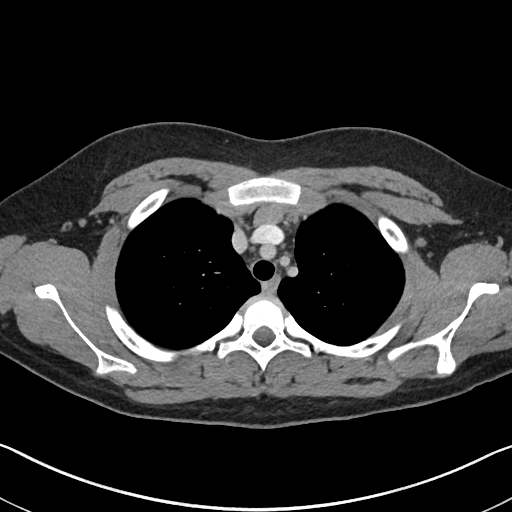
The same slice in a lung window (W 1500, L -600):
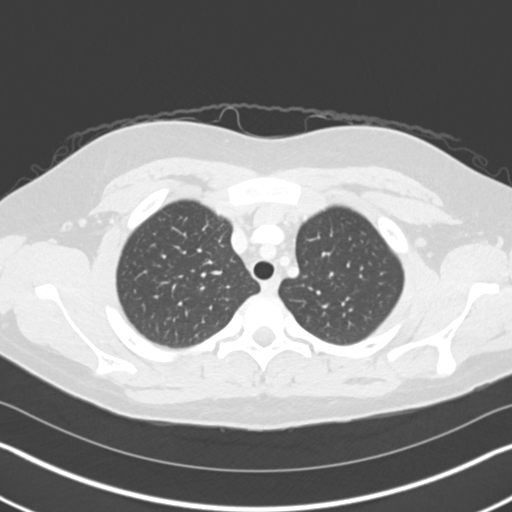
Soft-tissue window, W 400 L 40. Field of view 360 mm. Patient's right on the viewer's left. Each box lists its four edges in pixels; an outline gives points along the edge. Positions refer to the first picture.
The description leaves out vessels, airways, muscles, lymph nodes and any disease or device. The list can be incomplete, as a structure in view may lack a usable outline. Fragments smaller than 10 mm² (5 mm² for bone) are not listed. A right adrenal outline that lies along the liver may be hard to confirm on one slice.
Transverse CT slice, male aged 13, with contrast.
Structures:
[{"structure": "spinal canal", "location": ["left=255, top=326, right=274, bottom=344"]},
{"structure": "right lung", "location": ["outline (183, 199) (196, 200) (231, 223) (231, 247) (259, 285) (259, 290) (249, 296) (217, 332) (194, 345) (174, 348) (147, 339) (128, 320) (118, 299) (116, 268) (122, 248) (134, 230) (163, 206)"], "area": "about 73.7 cm² on this slice"},
{"structure": "left lung", "location": ["outline (335, 204) (364, 216) (399, 259) (403, 269) (403, 288) (389, 314) (364, 339) (348, 345) (325, 341) (307, 331) (278, 294) (280, 283) (300, 272) (296, 260) (296, 235) (300, 225)"], "area": "about 60.1 cm² on this slice"},
{"structure": "thymus", "location": ["left=253, top=205, right=283, bottom=227"], "area": "about 2.5 cm² on this slice"},
{"structure": "esophagus", "location": ["outline (275, 274) (278, 274) (280, 276) (276, 289) (271, 292) (264, 290) (261, 286) (261, 282) (267, 282)"], "area": "about 1.1 cm² on this slice"},
{"structure": "skeleton", "location": ["outline (46, 284) (51, 284) (56, 289) (59, 300) (69, 318) (95, 347) (114, 358) (123, 360) (131, 364) (135, 371) (131, 372) (125, 369) (112, 369) (106, 372) (98, 372) (97, 369) (99, 361) (97, 354) (73, 328) (66, 318) (60, 305) (51, 298) (41, 298) (35, 292) (35, 289) (38, 286)", "outline (107, 307) (115, 311) (139, 337) (151, 346) (160, 351) (171, 353) (172, 355) (170, 359) (166, 361) (150, 359) (136, 353) (129, 348) (120, 339) (111, 326) (106, 311)", "outline (163, 189) (167, 191) (159, 206) (134, 226) (130, 226) (129, 220) (134, 210) (150, 195)", "outline (260, 300) (267, 300) (277, 306) (284, 320) (291, 316) (301, 329) (321, 342) (336, 347) (350, 347) (398, 327) (383, 346) (369, 355) (354, 357) (316, 348) (308, 339) (291, 334) (284, 326) (284, 335) (292, 342) (306, 346) (309, 355) (293, 349) (283, 349) (271, 357) (263, 369) (256, 359) (243, 349) (235, 349) (222, 357) (219, 356) (221, 344) (234, 342) (242, 335) (244, 332) (242, 322) (233, 334) (216, 340) (212, 349) (197, 349) (222, 331) (236, 314) (243, 319) (247, 309) with a hole (261, 325) (267, 325) (276, 335) (272, 343) (265, 348) (251, 338) (254, 330)", "left=228, top=178, right=299, bottom=205", "outline (381, 218) (385, 218) (391, 221) (400, 230) (407, 246) (404, 251) (396, 250) (393, 248) (384, 237) (379, 228) (379, 221)", "outline (476, 283) (496, 284) (498, 286) (498, 290) (495, 293) (480, 294) (471, 303) (467, 313) (454, 331) (449, 343) (449, 350) (455, 365) (449, 373) (438, 372) (437, 365) (440, 351) (438, 346) (432, 343) (423, 343) (410, 347) (393, 359) (388, 357) (389, 353) (394, 349) (429, 338) (446, 328) (458, 318) (467, 305) (471, 287)"]},
{"structure": "outer skin contour", "location": ["outline (152, 122) (202, 124) (264, 139) (288, 138) (337, 127) (382, 128) (421, 140) (471, 170) (509, 186) (511, 373) (459, 395) (416, 407) (339, 421) (255, 429) (146, 419) (118, 413) (70, 393) (1, 355) (0, 201) (102, 136)"]}]